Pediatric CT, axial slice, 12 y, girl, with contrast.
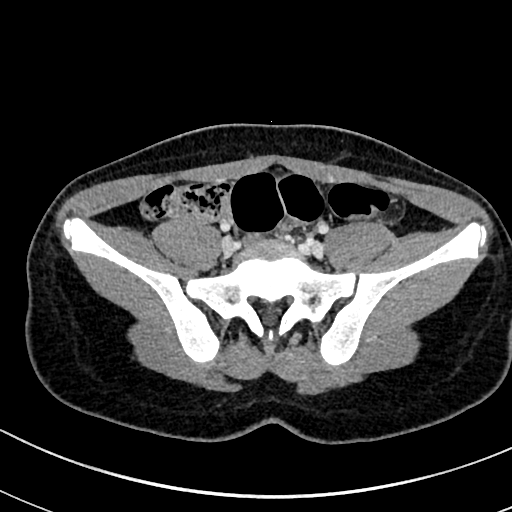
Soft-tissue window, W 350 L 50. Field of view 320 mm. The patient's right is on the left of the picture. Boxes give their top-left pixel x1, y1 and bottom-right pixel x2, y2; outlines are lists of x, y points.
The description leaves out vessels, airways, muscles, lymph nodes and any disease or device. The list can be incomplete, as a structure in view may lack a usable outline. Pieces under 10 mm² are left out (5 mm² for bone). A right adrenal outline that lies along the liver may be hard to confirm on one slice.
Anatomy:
[{"structure": "large intestine", "location": ["outline [259, 171, 269, 171, 277, 178, 289, 173, 308, 176, 317, 184, 325, 200, 326, 189, 335, 182, 351, 181, 380, 188, 388, 192, 390, 206, 379, 216, 347, 220, 334, 215, 326, 200, 316, 221, 303, 223, 286, 215, 275, 229, 261, 234, 246, 233, 231, 224, 227, 204, 225, 215, 211, 222, 183, 217, 149, 221, 139, 211, 142, 197, 162, 184, 168, 182, 178, 186, 200, 181, 225, 181, 233, 185, 241, 176]"]},
{"structure": "bones", "location": ["outline [75, 218, 80, 219, 105, 243, 134, 263, 176, 278, 183, 294, 205, 316, 219, 342, 217, 351, 210, 360, 195, 361, 185, 352, 166, 305, 147, 282, 106, 257, 72, 248, 71, 237, 66, 237, 64, 233, 64, 223]", "outline [284, 257, 296, 258, 323, 274, 352, 273, 355, 280, 351, 294, 336, 298, 319, 320, 302, 317, 282, 334, 279, 332, 282, 317, 293, 303, 293, 296, 287, 294, 271, 301, 249, 295, 246, 301, 263, 329, 259, 336, 241, 316, 224, 318, 204, 300, 190, 296, 186, 290, 190, 280, 224, 276, 244, 261, 259, 259, 270, 262]", "outline [472, 223, 482, 226, 485, 230, 484, 242, 478, 244, 477, 257, 440, 262, 401, 279, 380, 298, 369, 313, 351, 356, 336, 365, 324, 359, 320, 351, 322, 337, 332, 326, 337, 314, 354, 298, 360, 274, 396, 270, 420, 260]"]},
{"structure": "skin surface", "location": ["outline [229, 123, 320, 124, 359, 132, 456, 178, 491, 205, 511, 237, 510, 374, 493, 393, 471, 409, 424, 431, 377, 443, 331, 445, 309, 441, 277, 425, 266, 425, 218, 442, 162, 437, 81, 413, 61, 402, 42, 384, 26, 348, 26, 260, 34, 233, 53, 200, 71, 181, 94, 168, 172, 136]"]}]